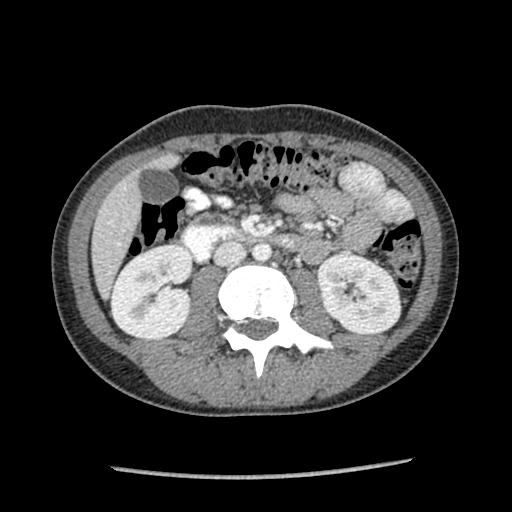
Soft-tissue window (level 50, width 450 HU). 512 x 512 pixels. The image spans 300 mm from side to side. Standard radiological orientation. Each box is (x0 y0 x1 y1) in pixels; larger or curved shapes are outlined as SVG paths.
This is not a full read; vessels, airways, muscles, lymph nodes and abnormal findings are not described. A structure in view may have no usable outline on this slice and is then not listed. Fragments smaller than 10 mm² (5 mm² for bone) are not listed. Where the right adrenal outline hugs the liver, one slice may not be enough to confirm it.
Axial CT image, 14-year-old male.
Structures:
The liver is at outline M166 155H175L179 159L170 167L151 165L141 169L136 175L140 197L139 216L117 267L109 295L104 299L96 280L92 259V235L96 214L111 191L127 175L137 167Z. The gallbladder is at (137 167 179 205). Duodenum at outline M194 223L227 224L256 238H266L284 234L298 235L303 241L298 249L291 250L265 242H257L247 246L234 239H226L217 245L209 261L201 264L195 262L192 251L180 241L185 228Z. The small bowel is at outline M186 186L197 187L209 194H218L226 196L232 201L233 204L229 208H224L218 205H212L205 209L192 211L190 210L189 201L183 194V190Z; outline M353 162H365L377 168L386 185L402 194L414 213L383 223L366 251L340 248L318 263L309 264L300 255L304 233L316 231L333 240L342 231L345 220L322 213L299 218L273 207L272 198L284 189L299 192L314 188L338 189L341 172Z. Large bowel at outline M179 196H182L186 202V214L175 238L144 247L126 258L125 256L128 248L140 223L144 205L161 208L168 205Z; outline M246 139L311 151L324 157L343 152L351 159L339 170L333 185L313 184L302 191L288 187L268 188L259 181L252 184L234 182L214 188L188 179L179 169V162L191 150L215 152L220 146L238 144Z; (372 218 421 290). Right kidney at outline M166 244L184 246L191 255V267L186 279L167 287L180 288L187 293L189 313L181 327L166 337H136L122 330L113 320L110 310L112 290L120 272L135 257Z. Left kidney at outline M348 255L364 258L381 268L397 289L399 317L382 332L363 334L352 331L334 318L324 306L319 269L334 257Z. The bone is at outline M254 265L265 271L276 269L281 272L295 296L289 317L308 333L330 342L332 347L312 346L304 353L294 342L289 347L274 345L267 352L262 373L259 376L256 374L252 353L247 348L233 349L224 334L231 328L250 339L263 340L278 329L279 323L269 316H247L238 323L222 308L218 297L221 286L232 271Z. The body surface (skin) is at outline M203 104L245 107L306 104L327 108L390 138L418 161L435 181L449 206L457 232V285L451 311L437 340L400 379L363 399L324 411L294 415H192L156 407L119 391L98 376L76 352L58 315L51 272L54 231L69 194L86 171L128 135L164 114Z.